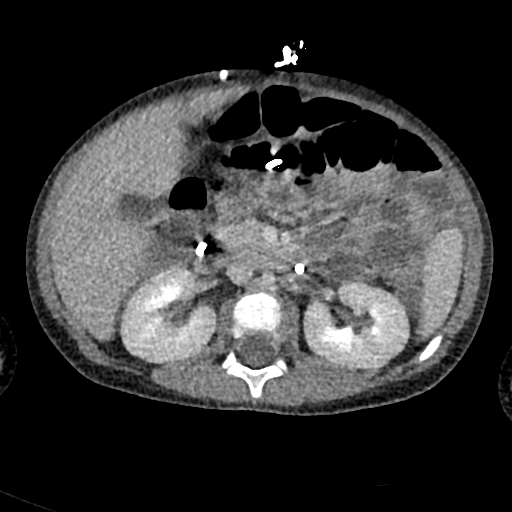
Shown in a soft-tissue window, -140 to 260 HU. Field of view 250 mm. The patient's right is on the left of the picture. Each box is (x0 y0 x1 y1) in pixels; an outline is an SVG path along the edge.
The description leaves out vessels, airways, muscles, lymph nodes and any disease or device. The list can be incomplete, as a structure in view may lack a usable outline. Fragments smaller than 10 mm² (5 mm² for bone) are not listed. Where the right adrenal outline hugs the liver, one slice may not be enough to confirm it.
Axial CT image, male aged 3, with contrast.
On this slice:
Spinal canal: outline M255 334L265 336L271 341L273 345V354L270 360L264 364L256 365L248 363L240 355L239 347L243 339L247 336Z. The liver is at outline M244 86L246 88L242 92L222 102L199 122L183 126L185 143L181 164L161 196L138 189H123L114 195L111 205L116 217L127 226L145 230L149 241L123 295L111 335L105 341L96 338L67 307L52 266L54 217L72 172L88 150L118 126L164 104L176 102L184 106L201 94Z; 43.3 cm². Gallbladder at outline M123 191H137L150 197L156 206V215L154 219L145 225H133L123 221L114 209V198L118 193Z; 2.9 cm². Spleen at outline M447 228H457L462 237L459 282L447 315L436 330L423 337L421 317L426 254L435 235Z; (444 210 453 219); 8.0 cm². Pancreas: outline M227 218H241L256 224L267 241L276 242L281 246L282 253L278 262L273 267H264L235 259L233 257L234 249L231 243L219 230L221 222Z; 4.7 cm². The duodenum is at outline M206 229L212 230L222 236L229 243L232 249L231 256L227 263L211 273L199 271L195 269L192 264V247L194 240L201 231Z; outline M209 175L224 176L229 182L228 189L224 193L216 196L211 201L209 200L206 186V178Z; outline M293 256L305 258L313 264L314 270L311 276L305 279H293L286 274L284 269V261L287 258Z; 5.8 cm². The small intestine is at outline M366 108L400 122L435 151L457 190L462 211L461 226L433 230L417 221L378 225L365 239L371 275L343 281L322 273L309 257L298 253V245L306 234L338 220L344 215L343 211L319 209L293 223L278 221L259 211L228 217L217 214L215 202L231 187V181L221 167L222 156L229 148L258 139L282 141L316 134L358 120Z; 55.9 cm². The large intestine is at outline M188 173L196 174L203 179L207 198L205 222L188 245L189 260L184 264L170 265L149 276L125 299L150 245L151 226L158 217L162 198L177 176Z; outline M276 83L295 86L304 95L324 94L351 100L358 103L362 110L354 120L283 139L261 134L238 142L198 147L188 144L186 126L198 125L222 104L245 92Z; outline M402 223L420 224L432 233L419 276L420 311L417 316L411 315L406 310L394 289L371 267L367 255V240L375 229Z; 35.6 cm². Right kidney: outline M173 267L191 270L196 281L190 290L160 310L166 323L171 327L183 326L195 308L208 306L216 315L215 328L198 350L185 357L164 362L147 360L133 354L124 345L122 318L133 294L151 277Z; 13.7 cm². Left kidney: outline M347 283H361L382 289L393 295L405 311L408 323L405 345L381 365L356 367L339 363L317 354L306 341L304 317L313 302H320L327 307L332 323L338 329L348 326L357 334L375 323L369 313L340 299L338 288Z; 14.0 cm². Bones: outline M230 355H232L238 363L252 370H258L272 366L280 361L284 364V368L279 375L267 379L261 388L260 394L258 396H254L247 382L243 378L229 373L224 366L225 361Z; outline M258 293H263L272 297L277 303L279 318L275 326L271 329L245 327L240 325L235 317L234 311L239 301L245 296Z; (421 338 439 359). The skin surface is at (1 320 17 389); outline M226 68L315 72L376 90L412 112L467 169L479 191L491 228V284L483 315L467 350L431 388L396 403L329 415H282L189 407L147 399L89 379L64 358L44 332L34 312L26 281V238L34 205L56 163L95 122L133 96L176 78Z; outline M509 354L510 358L503 371L501 390L503 393V398L510 409V413L504 408L498 391V380L500 376V370L504 360Z.